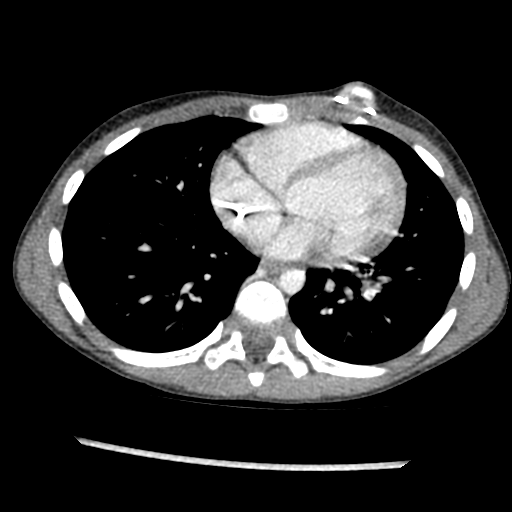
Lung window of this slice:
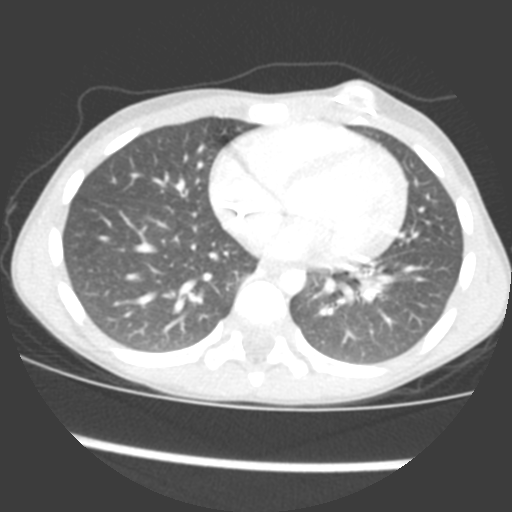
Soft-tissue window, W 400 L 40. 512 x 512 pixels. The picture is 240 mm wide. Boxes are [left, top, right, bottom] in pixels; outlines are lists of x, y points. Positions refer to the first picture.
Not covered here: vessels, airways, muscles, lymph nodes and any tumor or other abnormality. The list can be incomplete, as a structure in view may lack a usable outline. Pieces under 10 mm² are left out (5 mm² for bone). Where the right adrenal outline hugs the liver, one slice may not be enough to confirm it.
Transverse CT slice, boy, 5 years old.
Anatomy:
Right lung: outline 206,113 235,115 260,126 222,156 210,185 211,202 223,225 258,257 259,263 241,286 230,315 198,342 166,352 123,347 91,323 68,283 63,268 61,238 65,209 97,161 151,127
Heart: outline 306,120 334,122 374,143 393,159 403,175 406,195 400,226 381,250 360,263 346,267 306,266 263,257 241,243 221,222 212,206 212,172 217,159 229,146 252,134
Vertebral canal: [243, 330, 273, 358]
Esophagus: [268, 262, 283, 274]
Left lung: outline 356,125 387,132 414,151 450,195 463,234 459,275 440,317 407,351 376,363 352,363 322,353 306,340 289,312 290,299 303,288 310,270 347,271 359,280 360,294 368,302 388,281 386,276 375,273 374,260 400,235 407,182 396,160 383,147 350,128 with a hole 328,278 336,284 331,292 324,289 with a hole 346,286 353,291 354,297 341,302
Bone: [48, 229, 62, 265]; outline 60,283 64,283 72,291 79,302 84,314 80,323 74,319 62,301 58,290 58,286; [63, 170, 83, 203]; [105, 128, 139, 153]; outline 220,323 222,324 222,330 219,339 208,345 195,361 165,367 145,367 124,361 119,358 113,350 116,348 145,353 165,353 182,350 189,348 206,338; outline 235,331 239,332 241,335 241,344 244,351 244,358 238,359 231,357 226,359 216,368 210,368 205,361 206,354 208,351 217,349 221,345 228,342 232,336 232,333; [236, 281, 285, 323]; [248, 372, 263, 386]; [250, 104, 287, 122]; outline 278,336 282,337 285,340 287,347 294,358 305,365 307,371 303,375 296,377 290,368 282,361 278,361 275,363 270,363 268,361 267,357 273,349 276,342 276,338; outline 296,330 299,331 304,340 313,349 328,358 353,365 382,368 384,371 379,375 371,377 346,377 318,371 314,368 308,357 297,348 295,341; [354, 117, 366, 123]; [414, 145, 443, 176]; outline 451,309 454,309 456,313 447,331 434,346 427,351 421,352 425,339 429,332; [457, 198, 472, 233]; [460, 253, 475, 288]
Body surface (skin): outline 352,82 368,84 384,92 422,115 444,135 465,166 493,229 510,258 510,302 494,328 461,353 393,388 347,402 272,404 197,399 154,389 103,367 56,336 22,299 13,274 14,253 22,230 65,159 86,136 109,118 137,104 183,92 219,90 289,94